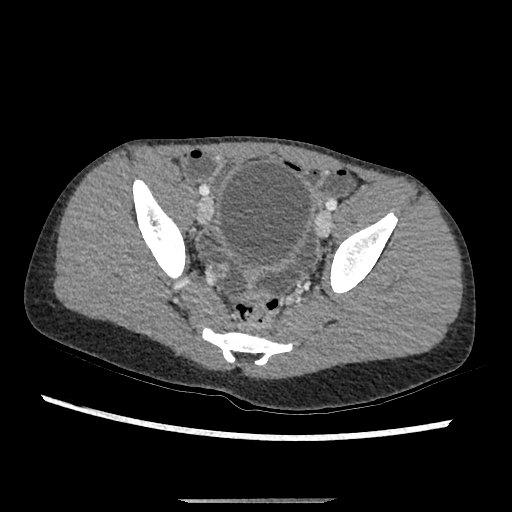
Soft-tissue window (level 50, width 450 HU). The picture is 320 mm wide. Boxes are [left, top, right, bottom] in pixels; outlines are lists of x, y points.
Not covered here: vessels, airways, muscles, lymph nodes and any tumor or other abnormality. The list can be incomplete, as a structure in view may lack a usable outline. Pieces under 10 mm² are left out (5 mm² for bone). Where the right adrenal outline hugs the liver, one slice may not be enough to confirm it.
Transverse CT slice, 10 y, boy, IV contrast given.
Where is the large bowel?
Outline 312,226 316,232 319,243 319,256 308,275 294,289 287,293 268,294 261,291 259,288 260,278 282,271 297,253; outline 337,168 346,168 351,171 356,181 356,187 350,194 345,197 334,200 321,200 318,196 320,188 329,174; area 10.4 cm².
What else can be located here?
Small bowel: outline 197,147 210,150 236,164 224,176 216,194 212,192 208,184 205,182 189,184 185,181 180,172 178,164 180,155; outline 210,223 212,225 213,235 223,251 243,271 258,277 255,288 238,289 229,295 223,295 219,292 210,271 198,257 194,241 197,232 204,225; outline 282,158 286,158 306,168 328,169 329,171 317,190 314,191 309,182 297,170 280,160; area 16.6 cm²
Bladder: outline 255,160 274,160 295,170 310,187 315,202 307,231 294,254 280,270 265,274 242,268 223,248 214,230 215,207 224,179 235,168; area 34.6 cm²
Rectum: outline 243,290 256,290 263,294 280,298 281,308 272,324 264,332 248,332 237,328 230,309 229,299 232,294; area 7.0 cm²
Bone: outline 137,179 147,186 157,204 176,225 182,236 185,261 181,273 176,278 169,276 162,269 139,229 132,191 133,183; outline 204,328 208,328 214,333 218,334 235,332 256,336 278,344 290,343 291,349 289,351 271,355 262,365 259,365 255,362 264,355 263,352 253,353 251,351 230,350 229,351 234,360 229,362 223,356 223,352 220,347 202,337; outline 390,212 397,218 397,221 371,269 352,288 341,293 335,292 330,284 330,272 333,257 340,244 351,235 374,224
Body surface (skin): outline 213,136 262,136 306,142 398,170 420,182 455,222 471,263 475,328 464,362 446,375 376,401 330,409 285,411 251,405 216,391 174,385 138,375 41,334 26,312 26,275 44,223 69,183 94,160 133,140